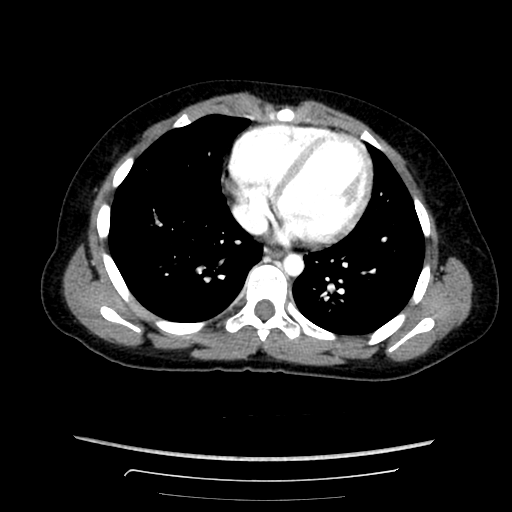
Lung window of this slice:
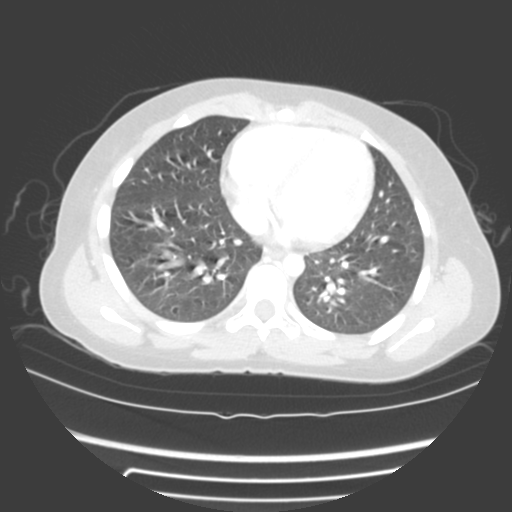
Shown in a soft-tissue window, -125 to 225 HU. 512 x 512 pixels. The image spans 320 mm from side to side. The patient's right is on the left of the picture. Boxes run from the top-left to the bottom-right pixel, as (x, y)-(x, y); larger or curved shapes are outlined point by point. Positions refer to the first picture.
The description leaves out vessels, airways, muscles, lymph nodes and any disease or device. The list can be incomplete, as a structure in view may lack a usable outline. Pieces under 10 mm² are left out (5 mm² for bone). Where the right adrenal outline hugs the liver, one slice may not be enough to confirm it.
Axial CT image, 10 y, female, with intravenous and oral contrast.
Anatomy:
[{"structure": "right lung", "location": ["outline (208, 116) (238, 118) (246, 122) (221, 156) (219, 190) (231, 217) (261, 253) (247, 270) (235, 296) (221, 310) (194, 321) (170, 319) (143, 304) (120, 271) (110, 246) (112, 208) (118, 189) (138, 159) (153, 144) (167, 133) with a hole (154, 212) (165, 225) (162, 229) (149, 225) with a hole (236, 237) (243, 241) (239, 246) (233, 243) with a hole (165, 251) (181, 257) (182, 263) (160, 270) (157, 266) (162, 262) with a hole (223, 256) (227, 258) (220, 268) (226, 274) (224, 280) (215, 279) (203, 284) (199, 277) (191, 275) (200, 261) (211, 268)"]},
{"structure": "heart", "location": ["outline (267, 123) (302, 123) (338, 130) (354, 136) (366, 148) (372, 165) (369, 199) (356, 224) (334, 243) (318, 249) (270, 245) (247, 231) (233, 216) (223, 183) (228, 153) (240, 134)"]},
{"structure": "spinal canal", "location": ["(255, 300)-(273, 319)"]},
{"structure": "esophagus", "location": ["(267, 248)-(282, 259)"]},
{"structure": "left lung", "location": ["outline (374, 152) (386, 158) (409, 195) (423, 238) (421, 267) (406, 302) (384, 323) (363, 333) (332, 331) (318, 325) (301, 311) (294, 297) (294, 284) (309, 260) (317, 263) (316, 258) (343, 240) (364, 215) (374, 190) with a hole (342, 257) (349, 263) (345, 269) (340, 265) with a hole (371, 267) (377, 269) (374, 275) (362, 276) (359, 273) with a hole (326, 275) (333, 280) (340, 277) (345, 281) (347, 292) (343, 296) (344, 301) (335, 306) (319, 299) (325, 288) (323, 278)"]},
{"structure": "left breast", "location": ["outline (387, 114) (397, 116) (419, 130) (439, 152) (441, 157) (441, 163) (439, 166) (430, 167) (422, 163) (405, 150) (386, 129) (383, 119)"]},
{"structure": "bones", "location": ["(97, 205)-(109, 236)", "outline (102, 306) (112, 309) (122, 319) (139, 328) (140, 330) (137, 332) (126, 325) (107, 320) (100, 311)", "outline (104, 255) (108, 256) (117, 268) (127, 288) (127, 300) (125, 300) (119, 294) (112, 283) (104, 265)", "outline (128, 159) (131, 159) (132, 161) (131, 166) (123, 179) (115, 186) (113, 184) (113, 177) (118, 168)", "(157, 321)-(202, 334)", "(175, 114)-(189, 126)", "outline (263, 265) (277, 268) (285, 277) (286, 294) (283, 307) (286, 315) (299, 324) (288, 310) (290, 303) (310, 322) (331, 333) (332, 339) (320, 339) (308, 335) (301, 326) (299, 327) (299, 334) (294, 338) (290, 338) (278, 327) (270, 328) (264, 340) (260, 339) (258, 329) (250, 324) (232, 332) (226, 328) (228, 320) (239, 313) (248, 301) (246, 292) (249, 275) (255, 268) with a hole (263, 297) (270, 299) (276, 310) (275, 314) (264, 323) (253, 313) (255, 303)", "(278, 111)-(293, 121)", "(361, 131)-(380, 147)", "outline (399, 315) (403, 315) (404, 319) (400, 326) (393, 333) (376, 343) (371, 344) (369, 342) (373, 334) (379, 328)", "outline (427, 317) (431, 318) (434, 322) (433, 326) (429, 330) (416, 333) (401, 343) (395, 349) (391, 351) (389, 350) (424, 318)", "outline (426, 267) (429, 269) (429, 280) (424, 294) (421, 299) (416, 302) (413, 297) (416, 284) (420, 274)", "outline (416, 200) (423, 206) (428, 216) (430, 231) (427, 235) (424, 233) (422, 229) (416, 211)"]},
{"structure": "skin surface", "location": ["outline (217, 79) (257, 80) (340, 92) (374, 104) (422, 132) (454, 173) (491, 252) (499, 298) (495, 317) (488, 329) (477, 340) (436, 365) (389, 381) (354, 381) (254, 371) (138, 369) (110, 361) (60, 330) (44, 309) (40, 284) (56, 239) (62, 201) (74, 174) (95, 144) (138, 106) (176, 88)"]}]